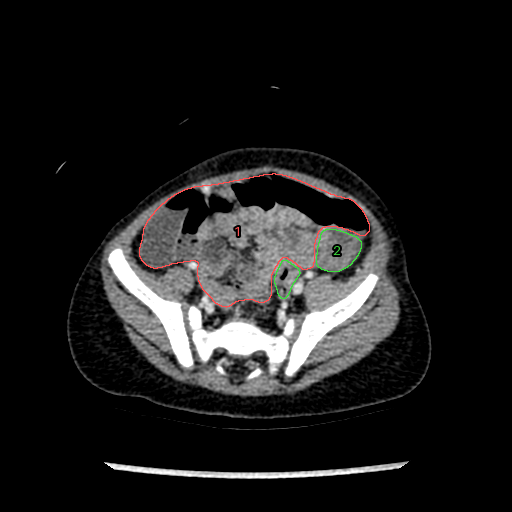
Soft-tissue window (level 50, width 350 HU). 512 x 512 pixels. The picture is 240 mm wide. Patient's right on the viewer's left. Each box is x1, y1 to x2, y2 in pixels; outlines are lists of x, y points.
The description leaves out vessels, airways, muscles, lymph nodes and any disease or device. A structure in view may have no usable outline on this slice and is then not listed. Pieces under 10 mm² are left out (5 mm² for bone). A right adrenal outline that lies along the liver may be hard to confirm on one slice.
Transverse CT slice, male, 2 years old, IV contrast given.
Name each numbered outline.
1: small intestine
2: large intestine
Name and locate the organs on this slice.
[{"structure": "small intestine", "location": ["outline [272, 173, 289, 176, 353, 200, 364, 212, 369, 231, 359, 235, 341, 227, 323, 227, 315, 240, 312, 267, 302, 269, 283, 257, 271, 275, 268, 300, 245, 299, 226, 307, 215, 303, 202, 289, 196, 261, 153, 268, 141, 260, 139, 247, 143, 228, 154, 211, 174, 194, 194, 186]"]},
{"structure": "large intestine", "location": ["x1=274 y1=260 x2=300 y2=298", "x1=316 y1=229 x2=361 y2=271"]},
{"structure": "bones", "location": ["outline [116, 249, 121, 250, 132, 271, 146, 287, 163, 300, 175, 302, 180, 305, 183, 326, 191, 355, 191, 365, 185, 366, 179, 361, 160, 319, 115, 274, 108, 258]", "outline [192, 306, 199, 311, 200, 329, 207, 333, 219, 330, 232, 322, 241, 322, 257, 328, 272, 338, 283, 336, 288, 343, 285, 357, 280, 362, 273, 362, 264, 349, 256, 349, 250, 353, 242, 354, 231, 353, 225, 347, 218, 345, 211, 351, 207, 359, 203, 360, 192, 338, 194, 330, 190, 325, 188, 315]", "x1=216 y1=365 x2=223 y2=372", "x1=251 y1=370 x2=258 y2=376", "x1=284 y1=320 x2=293 y2=335", "outline [370, 274, 375, 275, 377, 279, 362, 304, 349, 317, 328, 330, 315, 344, 297, 369, 288, 375, 286, 369, 290, 361, 291, 350, 299, 337, 306, 316, 316, 311, 322, 312, 341, 301, 354, 291]"]},
{"structure": "skin surface", "location": ["outline [256, 146, 308, 150, 343, 164, 376, 193, 393, 216, 403, 240, 409, 276, 427, 321, 431, 344, 429, 363, 422, 379, 405, 395, 342, 413, 241, 420, 187, 413, 114, 395, 96, 387, 78, 369, 67, 337, 69, 305, 84, 267, 105, 235, 145, 197, 194, 165, 222, 152]"]}]